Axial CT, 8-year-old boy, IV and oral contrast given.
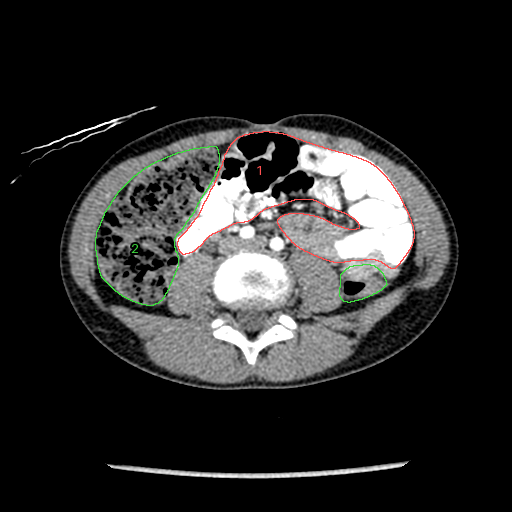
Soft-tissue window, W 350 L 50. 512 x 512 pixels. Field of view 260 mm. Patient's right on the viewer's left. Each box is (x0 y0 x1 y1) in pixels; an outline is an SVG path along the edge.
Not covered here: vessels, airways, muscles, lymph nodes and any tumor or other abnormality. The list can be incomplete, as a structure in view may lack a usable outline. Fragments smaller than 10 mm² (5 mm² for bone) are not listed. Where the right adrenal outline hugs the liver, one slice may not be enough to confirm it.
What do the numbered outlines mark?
1: small bowel
2: large bowel
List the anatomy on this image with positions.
Small bowel at outline M262 131L287 134L356 156L376 166L399 194L413 225L412 245L400 263L390 268L374 259L333 262L296 246L277 223L284 214H309L345 228L359 227L347 214L312 199H295L266 208L248 221L234 223L213 233L194 251L182 254L177 246L178 238L198 215L228 147L239 136Z. Large bowel: outline M208 146L218 149V167L194 212L174 239L178 266L167 292L153 305L122 296L101 277L97 264L95 237L104 212L117 192L145 167L177 152Z; outline M362 264H370L377 267L383 273L387 284L381 290L362 299L350 302L343 301L339 296L340 274L349 266Z. Bone at outline M282 316L289 317L295 324L291 337L266 345L257 353L255 360L251 363L247 360L239 346L229 341L220 339L214 334L215 329L213 323L214 321L218 320L225 326H228L240 333L248 341L255 342L268 330L276 325Z; outline M240 254H255L270 259L279 267L280 275L278 277H272L255 267H249L239 275L238 280L244 287L250 288L253 291L237 299L226 301L221 299L216 293L214 284L216 273L220 266L228 259Z. The body surface (skin) is at outline M307 113L340 116L385 138L424 172L444 201L457 235V267L449 294L429 326L404 349L371 367L316 384L276 389H208L185 385L143 371L103 346L74 310L60 270V242L66 219L80 192L101 165L132 140L179 120L226 116L269 126L290 116Z.